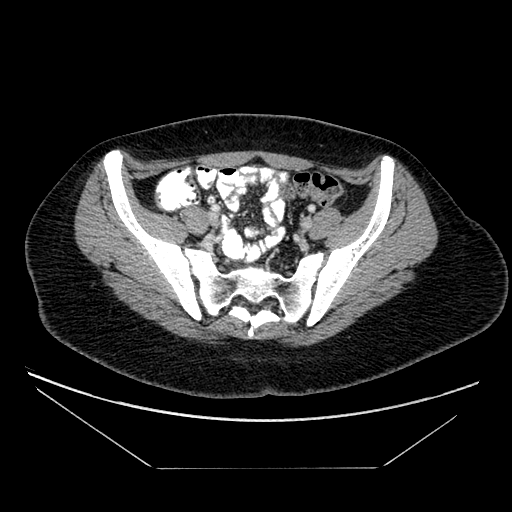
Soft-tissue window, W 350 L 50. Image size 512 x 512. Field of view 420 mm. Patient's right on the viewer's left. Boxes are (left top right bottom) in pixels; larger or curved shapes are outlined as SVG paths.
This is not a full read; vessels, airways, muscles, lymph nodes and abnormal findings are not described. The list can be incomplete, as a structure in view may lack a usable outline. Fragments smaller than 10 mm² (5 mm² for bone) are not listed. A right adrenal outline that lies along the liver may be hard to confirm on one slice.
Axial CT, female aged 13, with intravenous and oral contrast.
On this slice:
Small intestine: outline M195 164L217 169L257 164L288 171L289 177L277 184L279 197L285 203L281 220L285 234L282 239L254 261L243 262L225 256L222 252L221 235L223 213L228 216L229 225L246 242L262 238L268 233L260 200L266 187L261 184L251 185L240 197L235 213L221 199L214 182L207 189L199 184L194 173Z; (244 225 265 239)
Large intestine: (154 166 201 212); (280 170 345 207)
Bones: outline M112 151H118L122 157V183L136 221L152 237L179 246L186 259V248L201 250L210 255L222 275L256 268L289 279L303 258L321 253L322 261L309 289L311 301L301 315L295 321H287L275 295L253 301L241 293L234 294L227 304L212 314L200 296V280L189 263V276L201 315L199 319L190 315L157 264L116 211L104 166L106 155Z; outline M234 307L244 308L251 316H255L262 310L269 311L275 314L279 319L277 321H268L258 326H254L249 320L244 321L231 315L230 311Z; (248 328 253 336); outline M385 156L391 158L393 162L392 194L386 223L378 236L357 260L322 316L313 324L308 325L307 320L315 297L319 274L330 254L333 250L349 245L359 238L373 215L379 191L381 163Z
Skin surface: outline M231 113L313 118L384 138L410 152L499 247L510 272V289L498 317L477 335L371 381L322 393L237 399H210L141 383L77 353L53 337L40 320L24 253L29 223L46 195L85 152L101 142L171 122Z